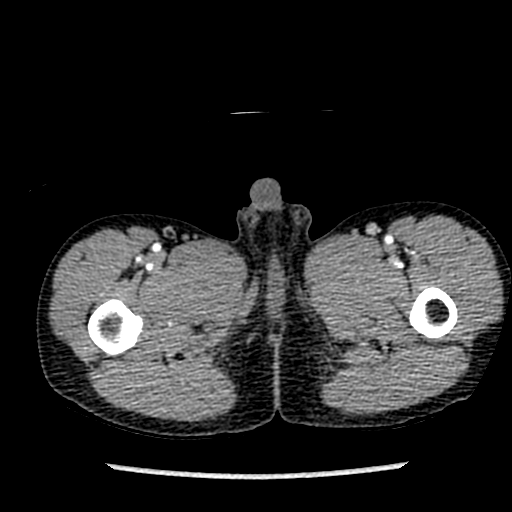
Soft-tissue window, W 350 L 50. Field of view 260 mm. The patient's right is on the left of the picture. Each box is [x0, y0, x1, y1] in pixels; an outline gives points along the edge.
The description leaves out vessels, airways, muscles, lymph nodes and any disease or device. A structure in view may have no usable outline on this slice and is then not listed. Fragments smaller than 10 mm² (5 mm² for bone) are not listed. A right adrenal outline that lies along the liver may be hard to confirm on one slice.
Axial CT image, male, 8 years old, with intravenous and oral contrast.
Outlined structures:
- Gonads (testes): [244, 210, 259, 226]; [288, 207, 308, 225]; 1.2 cm²
- Bones: [88, 299, 142, 354]; [409, 287, 457, 338]
- Skin surface: outline 262,180 275,183 290,200 305,209 318,230 331,228 366,208 406,201 448,204 467,212 487,228 510,259 510,300 489,359 468,395 436,415 390,429 329,431 274,421 239,435 167,439 109,425 52,388 40,363 36,310 46,270 69,236 98,218 129,213 168,216 213,234 227,235 234,229 252,188